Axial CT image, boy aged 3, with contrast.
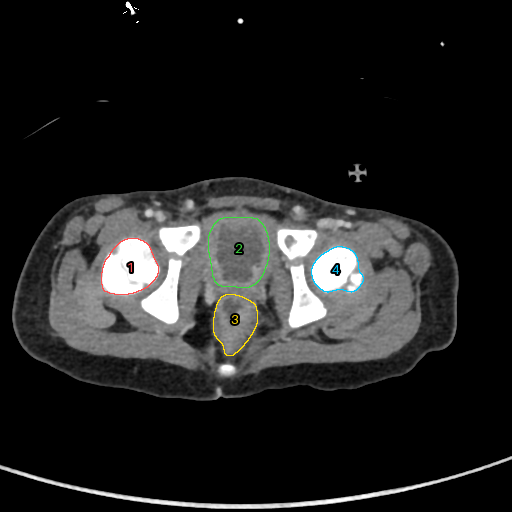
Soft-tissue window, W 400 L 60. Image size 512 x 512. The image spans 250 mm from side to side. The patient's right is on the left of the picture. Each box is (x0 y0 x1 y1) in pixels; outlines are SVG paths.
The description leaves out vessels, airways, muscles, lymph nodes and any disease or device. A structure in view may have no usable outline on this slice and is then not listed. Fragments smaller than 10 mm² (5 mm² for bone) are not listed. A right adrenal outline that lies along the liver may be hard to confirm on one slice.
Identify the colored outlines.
1: right femoral head
2: urinary bladder
3: rectum
4: left femoral head
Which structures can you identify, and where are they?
- Right femoral head: outline M127 238H138L149 245L158 265V273L155 279L141 290L128 294L109 293L102 288V267L112 249L120 241Z
- Urinary bladder: outline M223 217L257 218L267 232L269 241L267 264L260 279L249 287L221 286L214 281L212 276L208 235L213 224Z
- Rectum: (213 294 257 355)
- Left femoral head: (311 246 363 292)
- Other bones: outline M173 259L179 260L180 262L176 290L177 318L173 322L167 323L145 310L142 306V302L163 283L168 272V264Z; (160 226 199 254); (220 364 234 374); (278 230 316 258); outline M294 266H301L303 268L305 282L309 290L321 302L325 309V313L322 317L296 327L292 326L289 322L290 311L294 300V284L291 272V269Z
- Skin surface: outline M228 176L267 180L331 202L406 216L432 228L449 245L459 272L457 323L451 340L408 371L360 387L313 389L294 386L244 397L205 401L157 397L87 383L39 361L22 346L12 323L18 278L34 241L63 206L94 194L163 191Z